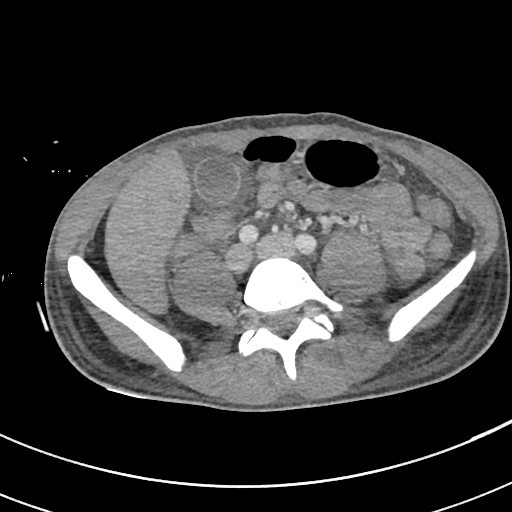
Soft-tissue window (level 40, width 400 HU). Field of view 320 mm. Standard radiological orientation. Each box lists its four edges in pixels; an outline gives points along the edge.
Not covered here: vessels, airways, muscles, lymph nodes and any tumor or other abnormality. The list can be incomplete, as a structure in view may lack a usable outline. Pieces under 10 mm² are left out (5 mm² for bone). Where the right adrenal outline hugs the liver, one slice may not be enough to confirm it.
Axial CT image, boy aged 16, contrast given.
On this slice:
[{"structure": "liver", "location": ["outline (164, 148) (170, 148) (180, 156) (189, 181) (190, 197) (182, 223) (164, 259) (166, 308) (163, 313) (154, 314) (133, 302) (115, 280) (106, 258) (105, 236) (110, 208) (119, 191) (150, 156)", "left=220, top=140, right=241, bottom=152"]},
{"structure": "gallbladder", "location": ["left=192, top=155, right=240, bottom=205"]},
{"structure": "stomach", "location": ["outline (324, 138) (351, 139) (373, 148) (381, 161) (381, 172) (378, 177) (366, 185) (352, 189) (335, 189) (316, 182) (304, 170) (302, 154) (308, 144)"]},
{"structure": "small bowel", "location": ["outline (297, 180) (302, 181) (309, 192) (317, 189) (352, 191) (388, 182) (402, 184) (409, 192) (413, 214) (431, 227) (424, 249) (424, 272) (410, 279) (396, 274) (386, 260) (380, 235) (362, 210) (352, 213) (311, 211) (289, 198) (280, 199) (270, 208) (259, 205) (258, 189) (261, 184) (288, 184)"]},
{"structure": "large bowel", "location": ["outline (219, 208) (226, 208) (233, 215) (235, 219) (235, 230) (233, 234) (230, 237) (216, 241) (208, 247) (194, 253) (178, 257) (175, 256) (173, 248) (178, 235) (193, 231) (189, 215) (207, 214)", "left=240, top=134, right=298, bottom=182", "left=416, top=194, right=452, bottom=260"]},
{"structure": "bone", "location": ["outline (71, 256) (78, 256) (123, 306) (178, 342) (183, 354) (183, 361) (178, 371) (170, 369) (133, 330) (97, 306) (75, 287) (67, 267)", "outline (321, 314) (326, 316) (332, 325) (332, 329) (328, 331) (330, 336) (327, 339) (309, 338) (299, 344) (294, 357) (294, 379) (287, 374) (284, 361) (278, 351) (263, 347) (244, 355) (239, 350) (240, 339) (248, 330) (253, 330) (254, 335) (260, 328) (265, 328) (279, 338) (287, 340) (305, 317) (314, 322) (314, 318)", "outline (276, 257) (286, 258) (299, 265) (323, 294) (339, 304) (341, 309) (335, 311) (326, 303) (314, 298) (271, 312) (260, 311) (248, 305) (244, 301) (244, 293) (253, 270) (261, 262)", "outline (472, 252) (475, 253) (475, 257) (463, 279) (401, 338) (398, 340) (391, 340) (389, 329) (397, 312) (433, 287)"]},
{"structure": "body surface (skin)", "location": ["outline (285, 112) (331, 112) (403, 132) (451, 152) (479, 174) (497, 199) (510, 237) (510, 308) (492, 343) (461, 371) (429, 385) (381, 397) (279, 411) (232, 411) (144, 399) (112, 391) (89, 379) (59, 347) (48, 323) (43, 291) (50, 236) (66, 203) (104, 166) (160, 134) (225, 118)"]}]